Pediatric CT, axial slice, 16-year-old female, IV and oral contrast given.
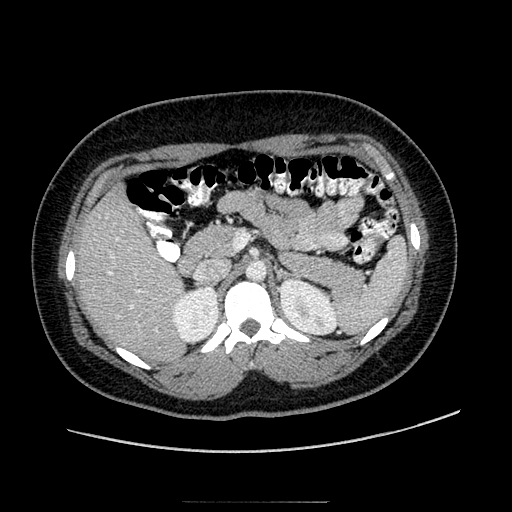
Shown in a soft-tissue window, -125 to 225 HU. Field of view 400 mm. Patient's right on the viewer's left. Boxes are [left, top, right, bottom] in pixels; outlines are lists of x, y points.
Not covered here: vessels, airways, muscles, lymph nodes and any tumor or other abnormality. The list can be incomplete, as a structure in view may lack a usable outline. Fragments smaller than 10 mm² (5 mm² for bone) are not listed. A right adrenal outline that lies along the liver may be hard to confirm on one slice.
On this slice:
- Vertebral canal: [241, 320, 259, 335]
- Liver: outline 119,182 123,183 127,200 155,250 175,268 183,284 183,290 172,305 171,321 186,349 171,361 147,359 112,340 96,323 81,294 78,262 84,225 99,200
- Spleen: outline 397,234 403,238 406,250 405,276 398,295 386,311 366,329 353,335 344,333 338,325 334,302 356,294 369,281 377,263 388,248 389,240
- Pancreas: [192, 225, 235, 255]; outline 279,251 306,254 343,263 360,271 364,275 364,281 362,285 352,293 341,296 333,295 325,285 285,266 278,257
- Duodenum: [177, 242, 197, 273]
- Small bowel: outline 244,188 297,198 307,202 311,208 329,199 338,201 357,196 363,198 364,205 355,222 345,230 347,243 340,249 331,252 322,248 311,251 283,249 275,246 236,211 218,213 217,204 223,195
- Large bowel: outline 261,153 287,159 327,154 355,158 376,173 391,191 398,212 395,231 370,261 358,264 352,258 350,234 362,218 379,219 384,213 373,194 324,195 320,198 304,191 288,196 261,189 256,183 244,186 222,184 212,190 203,206 184,204 166,219 165,223 179,246 179,255 173,263 165,260 130,201 127,181 139,172 160,168 203,163 228,168
- Right adrenal: [193, 282, 216, 286]
- Left adrenal: outline 275,265 279,266 287,273 298,275 301,278 293,276 283,276 280,280 276,280 275,277 277,273 274,268
- Right kidney: [173, 287, 218, 343]
- Left kidney: [280, 279, 336, 334]
- Bone: [65, 252, 75, 279]; outline 117,348 124,349 134,354 149,367 145,368 129,362 118,353; outline 242,282 261,286 269,297 274,318 279,318 288,327 304,335 308,340 302,342 286,336 278,343 262,339 249,343 238,341 227,353 225,341 230,335 227,334 211,351 202,351 218,326 227,322 225,316 226,295 231,288 with a hole 248,317 255,319 261,325 256,333 249,336 238,329 239,325; outline 384,318 386,318 387,321 381,331 366,342 361,343 361,341 370,328; [386, 173, 393, 179]; [410, 224, 420, 248]
- Body surface (skin): outline 242,90 311,90 344,96 383,114 417,145 436,171 449,198 455,221 457,263 443,318 427,348 400,377 366,397 322,411 223,421 185,419 105,397 68,371 52,348 40,320 32,282 32,236 44,193 72,149 90,131 113,116 171,98